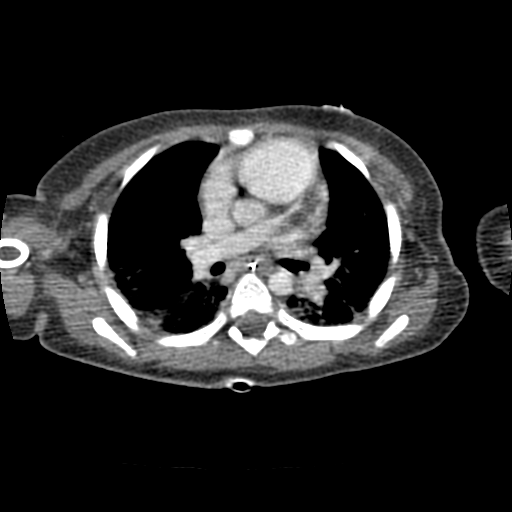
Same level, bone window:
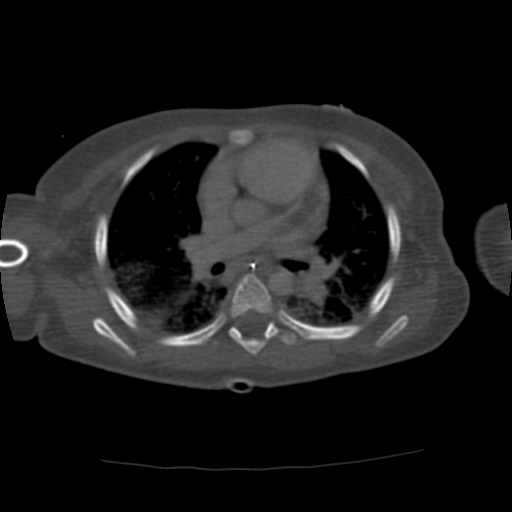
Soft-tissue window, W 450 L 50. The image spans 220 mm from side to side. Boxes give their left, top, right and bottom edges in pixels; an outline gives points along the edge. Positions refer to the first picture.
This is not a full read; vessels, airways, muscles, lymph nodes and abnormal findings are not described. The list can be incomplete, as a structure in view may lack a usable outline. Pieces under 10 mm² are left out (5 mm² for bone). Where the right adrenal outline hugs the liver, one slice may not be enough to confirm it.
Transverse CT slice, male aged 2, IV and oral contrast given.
Outlined structures:
The right lung is at outline (184, 142) (213, 144) (217, 151) (203, 171) (197, 188) (195, 198) (201, 216) (199, 232) (181, 237) (178, 246) (189, 264) (193, 286) (199, 283) (207, 290) (213, 287) (225, 289) (221, 298) (211, 296) (207, 306) (210, 318) (188, 331) (177, 327) (176, 322) (180, 318) (176, 307) (167, 304) (135, 305) (133, 299) (138, 288) (131, 282) (132, 276) (122, 267) (112, 268) (108, 259) (108, 227) (120, 195) (153, 158). The thymus is at outline (227, 144) (232, 144) (235, 146) (235, 149) (208, 168) (218, 156) (221, 149). Vertebral canal at left=241, top=312, right=264, bottom=334. Esophagus at left=242, top=254, right=265, bottom=273. Left lung at left=303, top=307, right=319, bottom=323; outline (322, 150) (335, 152) (359, 171) (379, 200) (387, 226) (385, 272) (363, 306) (348, 307) (351, 316) (346, 321) (330, 321) (322, 316) (330, 292) (329, 283) (340, 281) (336, 273) (342, 265) (341, 256) (326, 260) (317, 244) (327, 228) (330, 208) (330, 188) (320, 160). Bone at outline (3, 238) (15, 238) (23, 242) (27, 246) (28, 255) (24, 261) (19, 265) (9, 268) (1, 267) (0, 246) (1, 240); outline (96, 317) (102, 318) (118, 336) (135, 352) (135, 354) (132, 356) (128, 354) (122, 347) (108, 338) (100, 335) (94, 329) (92, 324) (92, 320); outline (102, 214) (104, 214) (106, 217) (107, 231) (105, 261) (102, 268) (100, 269) (94, 250) (94, 236) (98, 218); outline (106, 287) (112, 289) (118, 294) (133, 311) (136, 317) (136, 330) (129, 327) (115, 312) (109, 302) (104, 289); outline (154, 147) (156, 149) (154, 153) (123, 185) (122, 184) (124, 180) (125, 170) (141, 155); outline (220, 313) (224, 314) (225, 321) (204, 343) (199, 345) (177, 347) (165, 346) (158, 341) (168, 336) (188, 334) (197, 331) (212, 323); outline (271, 321) (274, 323) (274, 325) (279, 331) (276, 335) (268, 339) (261, 349) (255, 354) (250, 353) (246, 350) (232, 338) (228, 332) (230, 328) (234, 326) (240, 332) (241, 336) (244, 339) (253, 338) (257, 340) (263, 340) (265, 338) (263, 334); left=230, top=129, right=252, bottom=144; outline (247, 274) (253, 274) (264, 285) (270, 296) (270, 306) (272, 310) (270, 312) (260, 312) (255, 309) (248, 309) (244, 313) (233, 317) (230, 312) (232, 306) (232, 297) (237, 284); outline (280, 309) (282, 309) (293, 318) (313, 326) (331, 327) (344, 325) (359, 325) (361, 326) (361, 329) (351, 337) (343, 340) (305, 339) (295, 330) (284, 324) (278, 318) (278, 312); left=280, top=333, right=295, bottom=344; outline (334, 143) (344, 146) (358, 157) (363, 162) (367, 170) (368, 176) (366, 176) (354, 164) (344, 157) (332, 145); left=369, top=277, right=395, bottom=317; left=376, top=315, right=408, bottom=346; outline (389, 204) (393, 206) (398, 217) (401, 233) (400, 247) (397, 259) (395, 261) (393, 260) (393, 255) (391, 251) (388, 227) (388, 216) (386, 207). Body surface (skin): outline (290, 104) (336, 106) (368, 118) (407, 143) (428, 168) (440, 194) (447, 241) (469, 275) (465, 311) (455, 328) (439, 344) (394, 363) (309, 381) (276, 386) (199, 388) (143, 379) (82, 363) (54, 353) (14, 330) (1, 304) (1, 209) (12, 198) (32, 188) (64, 154) (106, 128) (158, 112); outline (495, 211) (504, 212) (510, 215) (510, 221) (505, 219) (497, 219) (492, 221) (488, 225) (483, 237) (483, 260) (487, 270) (493, 276) (504, 280) (510, 280) (510, 285) (506, 286) (497, 285) (488, 281) (482, 277) (474, 268) (474, 241) (478, 225) (487, 214).